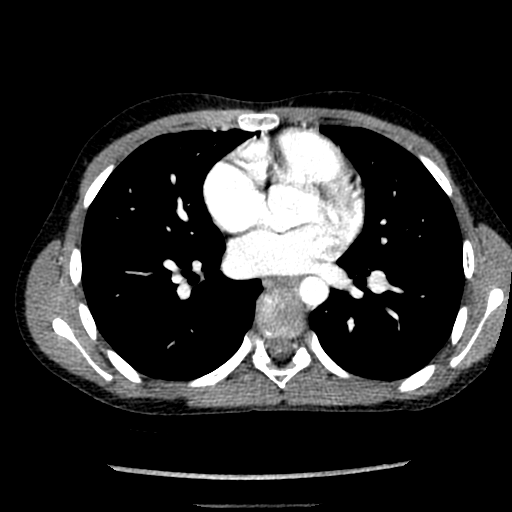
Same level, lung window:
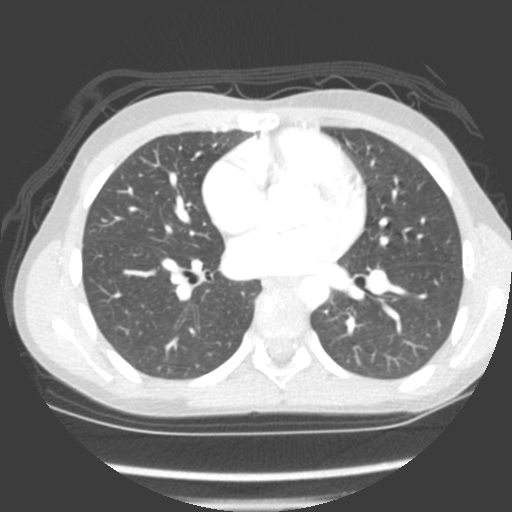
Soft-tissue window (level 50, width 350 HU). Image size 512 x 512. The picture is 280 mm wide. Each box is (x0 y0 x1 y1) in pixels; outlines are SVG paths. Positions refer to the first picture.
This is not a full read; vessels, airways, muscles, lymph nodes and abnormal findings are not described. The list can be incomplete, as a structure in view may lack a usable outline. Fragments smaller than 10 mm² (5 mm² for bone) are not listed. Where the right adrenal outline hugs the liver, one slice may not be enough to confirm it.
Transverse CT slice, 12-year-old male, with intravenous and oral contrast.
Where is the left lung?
Outline M326 127L368 130L409 153L443 191L457 222L463 285L455 318L441 346L422 366L403 377L379 379L345 369L326 352L310 324V315L334 291L343 292L355 300H362L368 293L378 296L385 292L405 293L404 289L391 283L378 267L367 269L365 285L361 288L354 282L355 277L339 263L364 230L366 186L340 144L324 132Z with a hole M384 304L400 316L399 331L395 320L384 311Z with a hole M350 315L354 317L356 326L349 334L345 320Z.
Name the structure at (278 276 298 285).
Esophagus.
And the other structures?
- Spinal canal: (269 337 292 359)
- Right lung: outline M230 130H240L248 136L209 168L201 185V196L211 222L223 238L224 249L217 269L230 280H258L261 284L253 303V318L237 349L214 369L188 379L154 377L136 369L110 344L88 305L82 281V238L86 216L110 175L150 140L181 132Z with a hole M179 195L188 213V222H183L175 213V199Z with a hole M167 257L183 269L194 286L187 300L177 297L170 274L161 264Z with a hole M193 259L202 262L206 279L201 283L190 270Z
- Heart: outline M293 127L322 134L343 153L361 185L363 216L351 242L330 261L300 271L277 272L253 265L231 246L206 205L204 185L211 169L240 145L261 134Z
- Bones: outline M58 317L68 325L74 337L89 358L101 370L111 376L110 379L108 380L101 375L89 363L79 348L73 342L55 332L52 326V322L54 319Z; (69 249 81 284); outline M81 304L87 308L93 319L96 332L94 339L88 334L81 321L79 314V306Z; outline M109 166L112 167L110 172L92 200L88 205L85 206L84 197L86 192L95 179Z; outline M108 351L115 353L127 363L137 374L139 381H132L121 373L110 360L108 356Z; outline M246 336L250 341V348L240 362L230 372L211 385H191L195 380L209 374L228 361L239 350Z; (239 114 277 130); outline M256 340L261 341L263 344L265 352L269 358V361L265 365L269 369L284 371L293 368L296 365L293 361V358L296 352L301 347L305 349L309 355L310 360L307 365L298 370L288 379L282 388L255 365L253 356L256 352Z; outline M314 335L321 349L347 375L346 376H340L334 373L321 362L311 346L312 337Z; outline M431 365L434 367L433 371L428 379L422 385L412 390L403 391L400 388L402 383L408 378Z; outline M421 157L427 158L431 161L445 176L451 188L450 194H448L443 189L424 164Z; outline M495 288L500 289L503 294V299L501 303L493 309L483 320L475 339L465 355L457 364L452 366L450 363L452 359L459 355L465 349L484 318L489 294Z; (452 307 466 343); (463 241 474 277)
- Skin surface: outline M328 90L380 96L413 110L429 121L452 145L510 228V301L489 359L472 382L449 401L422 411H250L157 416L133 413L102 403L57 377L34 356L24 342L16 320L14 297L18 275L76 157L102 125L134 104L167 94L205 93L244 100H275Z